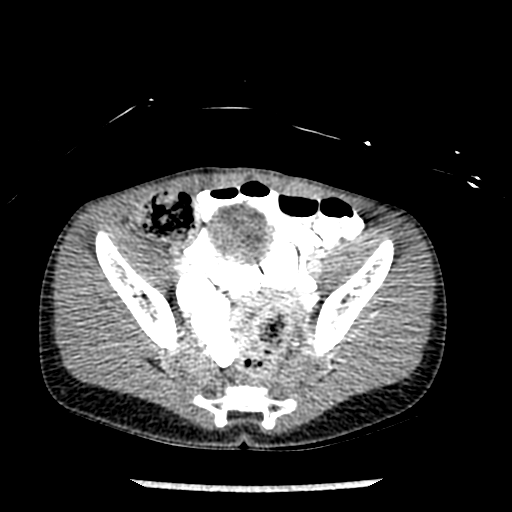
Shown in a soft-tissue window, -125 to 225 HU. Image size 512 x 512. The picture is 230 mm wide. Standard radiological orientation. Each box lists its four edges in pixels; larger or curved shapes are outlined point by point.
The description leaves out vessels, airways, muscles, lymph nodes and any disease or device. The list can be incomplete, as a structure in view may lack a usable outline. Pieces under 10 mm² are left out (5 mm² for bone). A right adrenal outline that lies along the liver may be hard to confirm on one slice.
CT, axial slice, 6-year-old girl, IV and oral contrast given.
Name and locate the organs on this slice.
| Label | Position |
|---|---|
| Small intestine | outline (249, 181) (261, 182) (278, 192) (301, 199) (345, 200) (362, 217) (364, 229) (355, 237) (331, 246) (313, 261) (311, 272) (317, 287) (317, 302) (312, 309) (306, 310) (292, 293) (283, 290) (255, 291) (233, 302) (230, 330) (238, 357) (230, 367) (221, 368) (206, 354) (184, 321) (176, 305) (175, 286) (183, 265) (184, 250) (197, 241) (202, 231) (202, 210) (197, 195) (205, 189) (233, 187) with a hole (221, 203) (252, 205) (272, 226) (274, 249) (260, 264) (232, 266) (207, 243) (209, 212); about 30.3 cm² on this slice |
| Large intestine | outline (162, 189) (183, 191) (194, 200) (199, 208) (200, 229) (193, 242) (187, 246) (161, 243) (141, 237) (130, 227) (129, 214) (131, 210) (146, 195); left=244, top=301, right=295, bottom=355; about 10.7 cm² on this slice |
| Urinary bladder | outline (233, 203) (246, 203) (253, 206) (271, 224) (273, 245) (267, 256) (256, 265) (239, 265) (230, 261) (213, 249) (208, 242) (207, 224) (212, 212) (220, 205); about 6.7 cm² on this slice |
| Rectum | left=239, top=351, right=277, bottom=380; about 1.9 cm² on this slice |
| Skeleton | outline (100, 231) (108, 235) (129, 266) (166, 300) (175, 324) (174, 337) (170, 345) (163, 345) (151, 339) (109, 282) (96, 253) (96, 238); outline (246, 385) (265, 388) (267, 392) (264, 395) (270, 400) (282, 402) (290, 398) (296, 403) (295, 408) (288, 413) (283, 413) (278, 416) (275, 419) (273, 427) (269, 429) (261, 424) (264, 419) (264, 415) (261, 411) (228, 409) (225, 418) (227, 422) (219, 427) (214, 421) (214, 414) (193, 401) (197, 395) (207, 400) (216, 400) (226, 395) (226, 389) (228, 387); outline (387, 239) (391, 241) (393, 254) (382, 284) (360, 310) (343, 336) (344, 338) (320, 354) (314, 346) (313, 340) (322, 305) (334, 291) (363, 266) (380, 244) |
| Outer skin contour | outline (201, 167) (271, 171) (310, 180) (338, 192) (393, 205) (419, 223) (433, 246) (441, 269) (447, 325) (437, 373) (414, 405) (392, 418) (340, 437) (290, 449) (260, 451) (198, 449) (161, 443) (80, 417) (55, 400) (46, 386) (40, 366) (38, 310) (46, 264) (65, 224) (80, 207) (98, 197) |